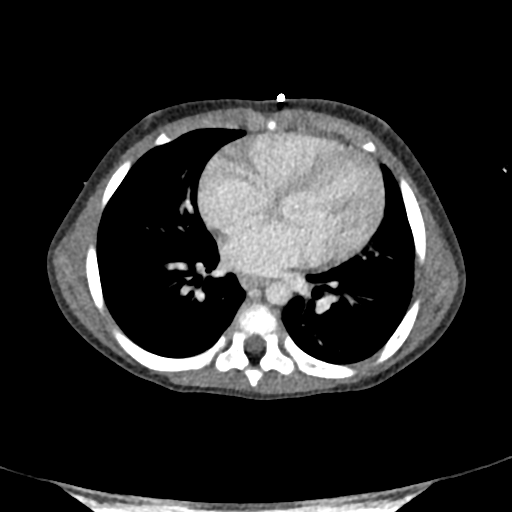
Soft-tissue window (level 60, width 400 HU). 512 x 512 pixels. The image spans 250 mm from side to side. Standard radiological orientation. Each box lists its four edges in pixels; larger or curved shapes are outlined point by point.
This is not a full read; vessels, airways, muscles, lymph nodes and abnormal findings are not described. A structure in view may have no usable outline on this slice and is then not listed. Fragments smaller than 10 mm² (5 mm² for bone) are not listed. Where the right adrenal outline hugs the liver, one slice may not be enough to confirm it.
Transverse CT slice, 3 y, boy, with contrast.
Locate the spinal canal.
At left=245, top=334, right=264, bottom=352.
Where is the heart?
Outline (292, 131) (339, 142) (371, 157) (383, 184) (381, 217) (359, 250) (322, 271) (279, 275) (237, 271) (224, 260) (198, 209) (200, 177) (211, 158) (238, 138) (252, 133); about 51.9 cm² on this slice.
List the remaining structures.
- Right lung: outline (198, 128) (229, 128) (244, 132) (207, 162) (198, 183) (197, 206) (219, 253) (219, 261) (212, 274) (215, 277) (234, 274) (245, 291) (245, 298) (229, 326) (209, 348) (187, 357) (166, 357) (131, 340) (108, 311) (98, 269) (97, 230) (106, 204) (136, 160) (151, 148); about 54.7 cm² on this slice
- Esophagus: left=245, top=275, right=266, bottom=288
- Left lung: outline (385, 169) (399, 189) (413, 241) (413, 284) (409, 301) (391, 334) (366, 357) (356, 361) (331, 361) (323, 354) (312, 355) (294, 340) (282, 316) (295, 298) (303, 301) (301, 316) (309, 303) (312, 304) (311, 311) (322, 316) (341, 300) (352, 310) (356, 305) (363, 305) (359, 299) (375, 300) (374, 297) (354, 295) (342, 289) (338, 279) (319, 281) (316, 277) (350, 268) (360, 261) (393, 259) (374, 244) (386, 215); about 24.2 cm² on this slice
- Skeleton: left=86, top=250, right=101, bottom=305; left=103, top=164, right=128, bottom=201; outline (117, 334) (124, 336) (133, 344) (147, 352) (164, 358) (174, 359) (192, 358) (198, 356) (212, 348) (220, 339) (222, 338) (224, 342) (211, 359) (201, 367) (178, 371) (161, 371) (144, 365) (130, 355) (118, 341) (116, 337); left=157, top=135, right=167, bottom=143; outline (255, 306) (263, 306) (275, 320) (273, 332) (277, 338) (278, 349) (293, 363) (292, 369) (288, 373) (282, 373) (275, 369) (262, 369) (260, 362) (266, 353) (266, 341) (258, 333) (248, 333) (243, 340) (243, 351) (247, 359) (244, 369) (233, 367) (222, 371) (216, 365) (218, 356) (229, 349) (234, 335) (242, 330) (240, 318) (245, 312); left=246, top=370, right=261, bottom=384; left=268, top=122, right=275, bottom=129; outline (288, 338) (299, 349) (309, 356) (329, 364) (334, 364) (348, 368) (351, 371) (351, 374) (345, 377) (321, 377) (311, 375) (303, 371) (285, 346) (285, 341); left=365, top=144, right=373, bottom=149; outline (415, 305) (417, 307) (417, 312) (409, 333) (400, 346) (391, 355) (385, 359) (381, 359) (381, 355) (388, 341) (404, 317); outline (403, 183) (405, 183) (413, 193) (423, 220) (425, 231) (425, 253) (423, 256) (420, 256) (416, 249) (414, 236) (408, 220) (402, 194)
- Outer skin contour: outline (218, 98) (249, 101) (319, 98) (348, 104) (382, 120) (407, 145) (421, 165) (457, 239) (465, 268) (465, 287) (457, 311) (443, 334) (394, 375) (364, 389) (289, 399) (246, 399) (207, 392) (176, 391) (143, 379) (109, 359) (64, 316) (50, 285) (48, 252) (58, 227) (98, 163) (124, 134) (149, 114) (176, 104)